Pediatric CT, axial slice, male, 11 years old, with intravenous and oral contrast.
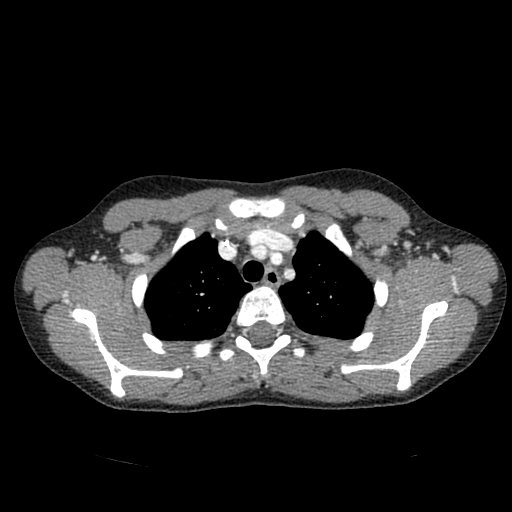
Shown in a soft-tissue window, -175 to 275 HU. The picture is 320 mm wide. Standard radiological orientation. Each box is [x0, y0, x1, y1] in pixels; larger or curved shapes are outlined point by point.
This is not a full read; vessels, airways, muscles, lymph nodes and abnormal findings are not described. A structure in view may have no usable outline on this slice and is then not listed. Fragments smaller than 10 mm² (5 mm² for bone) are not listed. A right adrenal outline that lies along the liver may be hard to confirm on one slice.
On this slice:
The right lung is at outline 204,234 215,241 217,255 232,264 250,288 238,299 225,328 218,335 201,339 159,337 146,309 146,293 152,281 176,255. Spinal canal at outline 259,323 269,324 273,328 275,333 273,340 266,346 257,346 250,339 250,333 252,329. The esophagus is at outline 270,266 275,269 279,277 280,282 277,288 267,285 263,279 265,269. Left lung at outline 311,232 316,232 341,253 371,288 371,307 363,317 358,333 352,337 335,337 304,330 280,295 280,288 296,278 293,260 298,245. Bones at outline 76,308 86,309 94,314 101,342 107,351 121,364 130,369 146,371 173,371 179,368 182,371 181,376 175,378 147,375 125,375 120,382 124,394 121,396 114,394 110,388 111,375 109,368 96,345 96,341 92,339 89,328 85,324 76,321 71,315 71,312; outline 142,274 145,274 147,278 147,283 141,303 138,306 136,305 132,297 132,286 135,279; outline 144,333 148,333 156,338 162,344 161,347 164,352 156,353 153,351 144,341; [172, 228, 194, 252]; [194, 343, 210, 357]; [216, 219, 226, 229]; [220, 349, 233, 360]; outline 276,198 284,203 284,208 280,214 273,217 262,215 259,212 247,217 238,217 234,215 229,208 229,205 237,199 244,199 250,201 268,201; outline 282,335 289,336 290,341 285,346 279,349 269,359 267,363 267,371 264,374 260,372 260,366 258,362 248,352 238,347 236,344 236,338 238,336 241,336 249,342 250,346 253,349 261,350 271,347 274,342; outline 263,286 270,288 276,295 279,300 284,319 276,324 272,324 265,319 258,319 248,326 238,323 238,314 245,297 255,289; [292, 214, 304, 228]; [294, 349, 303, 356]; outline 332,224 338,226 342,236 351,249 351,254 348,254 340,249 326,236 326,230; outline 441,301 447,303 447,309 443,315 434,318 430,322 425,343 411,363 409,372 410,384 408,387 401,390 398,389 397,383 399,379 399,372 395,369 373,368 359,369 349,373 342,372 341,368 343,365 381,365 395,361 404,356 418,340 421,331 421,315 424,308 431,303; outline 366,332 372,333 372,338 369,344 361,350 353,350 350,347 355,339; outline 377,281 384,282 387,286 387,298 385,303 381,306 377,303 374,291 374,286. Skin surface: outline 339,168 364,170 390,181 434,218 483,241 505,272 508,294 492,337 464,369 422,397 399,405 360,409 278,405 222,407 186,413 117,409 97,401 56,374 38,358 28,343 14,299 16,275 24,257 41,239 84,217 124,182 159,174 265,182.